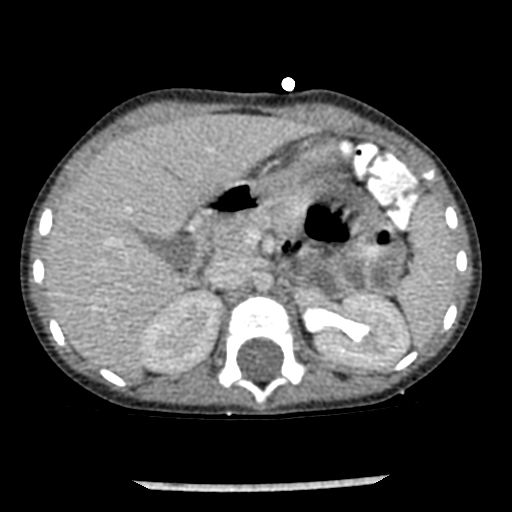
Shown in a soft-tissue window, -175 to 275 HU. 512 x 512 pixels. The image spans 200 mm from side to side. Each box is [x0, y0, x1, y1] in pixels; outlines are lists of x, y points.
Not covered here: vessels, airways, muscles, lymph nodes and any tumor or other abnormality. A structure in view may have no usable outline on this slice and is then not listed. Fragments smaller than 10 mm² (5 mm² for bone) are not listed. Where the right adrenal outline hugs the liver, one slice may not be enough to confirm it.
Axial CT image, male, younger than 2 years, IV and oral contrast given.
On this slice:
Spinal canal at outline 258,337 273,340 278,344 283,352 281,368 271,379 248,379 242,374 236,363 236,355 240,346 246,340. Liver: outline 208,114 273,117 321,129 276,146 240,175 209,192 176,233 159,233 138,226 132,229 140,246 171,269 183,287 139,330 137,354 144,376 136,385 85,359 62,331 46,292 48,234 63,196 107,145 147,126. The gallbladder is at outline 137,228 163,236 190,237 197,246 196,258 192,263 183,267 173,267 164,263 150,253 140,243 134,233 134,230. The spleen is at outline 426,193 434,196 441,204 453,243 455,275 451,299 439,325 425,344 416,347 410,337 408,320 396,297 396,289 412,263 412,216 418,200. Stomach: outline 326,140 335,140 337,142 340,160 335,166 315,173 274,195 267,197 263,194 258,181 263,175 288,166 304,150. Pancreas: outline 258,210 264,210 266,212 267,222 264,225 248,225 245,228 243,232 243,253 238,257 219,260 217,257 220,247 214,236 215,225 219,221 226,218. The duodenum is at outline 246,179 254,180 258,184 263,197 263,206 222,218 213,225 212,235 217,244 217,253 210,268 213,289 187,290 184,285 186,272 199,255 198,242 188,230 190,219 201,202 212,192 237,180. The small intestine is at outline 331,171 349,174 379,205 406,246 403,273 393,296 357,289 338,299 331,299 319,288 302,287 276,272 276,241 269,230 265,200 308,178. Large intestine at outline 343,137 359,142 373,142 391,150 404,160 422,181 425,189 413,206 406,232 402,233 398,230 381,205 350,171 339,147. Right kidney at outline 200,290 217,296 224,307 219,333 210,353 195,367 179,373 162,373 146,367 139,352 139,338 146,323 169,302. The left kidney is at outline 356,291 370,292 387,298 398,308 407,324 409,348 387,369 374,371 348,367 324,358 314,347 313,336 328,329 336,330 358,343 364,340 371,329 370,324 347,317 338,308 345,296. The skeleton is at [33, 259, 44, 282]; [39, 209, 52, 235]; [50, 320, 64, 345]; [100, 369, 124, 386]; outline 259,296 273,300 284,309 288,318 288,331 292,338 293,356 304,369 297,383 287,378 260,402 249,389 236,380 227,387 219,380 219,375 226,364 226,343 230,335 232,311 250,297 with a hole 258,336 272,339 284,353 281,368 284,377 274,380 263,392 240,378 241,374 236,363 236,354 240,345 245,340; [395, 352, 416, 369]; [423, 170, 433, 179]; [443, 305, 456, 329]; [445, 207, 457, 228]; [456, 251, 466, 271]. Outer skin contour: outline 167,88 276,94 331,90 377,109 432,150 449,171 467,203 481,255 477,302 463,334 449,354 404,391 383,401 274,415 134,409 108,401 69,377 42,346 24,306 20,253 28,216 57,164 105,114 130,98.